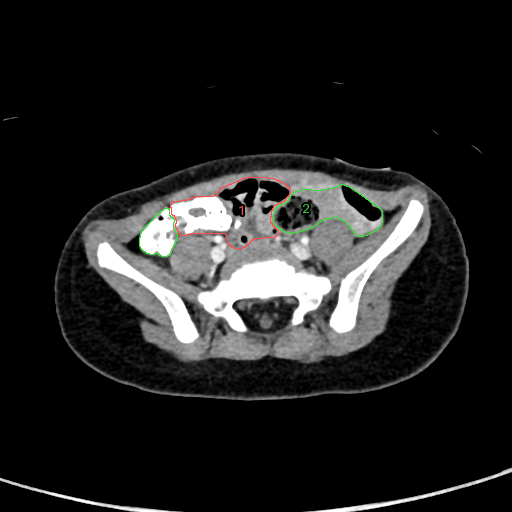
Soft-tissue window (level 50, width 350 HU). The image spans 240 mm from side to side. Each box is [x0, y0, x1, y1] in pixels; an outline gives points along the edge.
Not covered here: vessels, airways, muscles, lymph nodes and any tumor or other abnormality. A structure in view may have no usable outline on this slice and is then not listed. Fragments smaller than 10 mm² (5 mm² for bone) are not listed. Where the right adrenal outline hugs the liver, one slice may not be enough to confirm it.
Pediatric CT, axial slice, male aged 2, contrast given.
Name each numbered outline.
1: small intestine
2: large intestine
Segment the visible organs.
Large intestine: outline 164,208 169,209 169,214 174,219 173,227 177,234 175,244 170,254 167,256 161,256 157,253 146,253 139,246 140,233 154,216; outline 340,184 351,187 381,209 382,222 375,231 358,236 344,221 332,217 308,229 289,233 278,228 272,221 275,208 284,203 293,192 301,189 332,188
Small intestine: outline 245,177 274,178 289,187 289,195 271,211 270,221 278,230 275,237 256,238 245,247 234,248 227,243 224,233 178,233 176,220 171,214 171,202 215,195 221,187
Skeleton: outline 104,242 135,270 178,296 197,332 196,338 187,343 179,340 165,306 151,290 133,278 99,264 97,251 99,245; outline 274,259 293,267 296,273 324,277 329,281 329,290 321,296 316,307 302,316 299,323 292,322 294,312 300,304 294,295 236,299 231,307 239,316 245,328 243,331 234,329 223,316 208,311 198,299 201,293 213,291 221,281 228,280 244,265; outline 412,200 418,201 423,207 415,227 401,243 378,263 368,276 359,295 354,325 344,332 336,331 330,325 330,320 338,304 342,280 366,261 384,243 399,223
Outer skin contour: outline 264,152 315,154 361,166 399,170 426,184 447,205 465,245 469,289 461,322 443,352 420,373 382,389 263,401 153,393 115,381 87,365 66,342 54,303 58,261 68,237 82,217 115,194 187,166 226,156